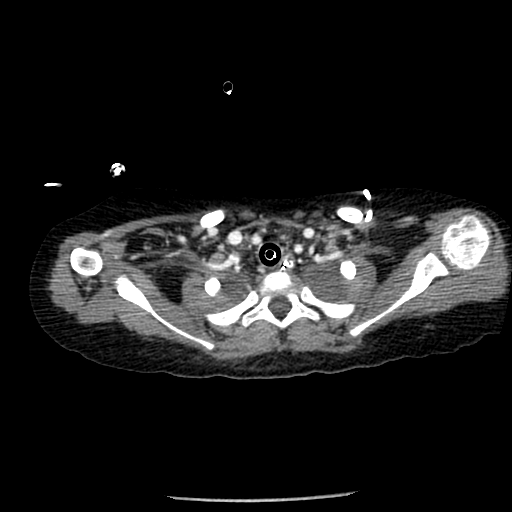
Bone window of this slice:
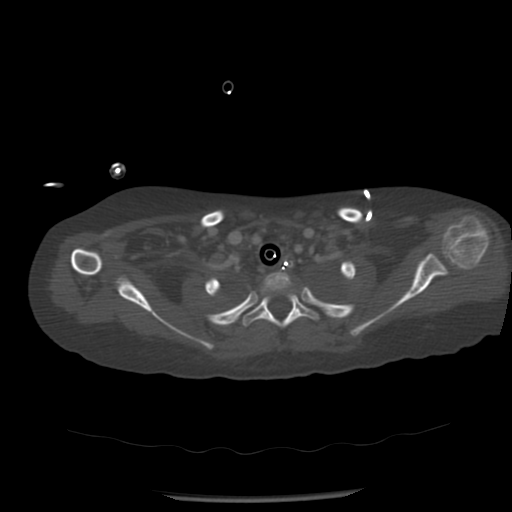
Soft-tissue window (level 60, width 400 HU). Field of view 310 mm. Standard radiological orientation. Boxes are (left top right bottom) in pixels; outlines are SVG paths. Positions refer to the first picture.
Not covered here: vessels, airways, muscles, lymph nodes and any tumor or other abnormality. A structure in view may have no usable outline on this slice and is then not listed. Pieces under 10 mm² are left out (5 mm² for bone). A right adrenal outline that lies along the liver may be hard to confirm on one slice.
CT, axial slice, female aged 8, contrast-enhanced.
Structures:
The spinal canal is at (269 294 291 317). The esophagus is at (278 255 294 271). Bones at (70 247 102 275); outline M120 277H124L131 282L144 295L152 309L163 320L190 336L209 342L213 346L209 349L200 342L178 333L160 321L150 312L137 304L123 298L117 290L116 283L117 279Z; (200 210 223 228); (204 277 220 296); outline M252 291L255 292L257 295V301L253 305L244 310L234 322L224 326L215 324L209 320V314L219 313L232 308L242 302Z; outline M289 293H294L303 305L318 315V318L312 319L310 317L302 316L295 319L284 327H281L264 319H256L245 326L242 324V319L244 315L257 306L265 296H269V300L267 303L268 309L273 316L281 322L292 308V303L288 297Z; (261 272 291 292); outline M304 287H307L314 297L323 302L352 304L353 309L345 317H331L327 315L319 306L304 301L302 299L301 292Z; (337 207 362 223); (340 261 355 279); outline M429 253H432L440 261L447 270V273L445 275L435 276L423 291L384 314L356 335H352L350 333L351 330L356 326L386 311L409 289L418 263Z; (443 216 488 269). Skin surface at outline M139 187L269 198L413 187L465 198L489 208L510 225V298L499 327L486 337L452 352L398 359L372 367L274 379H235L144 373L102 365L63 347L41 327L30 303V271L42 241L56 225L120 191Z.